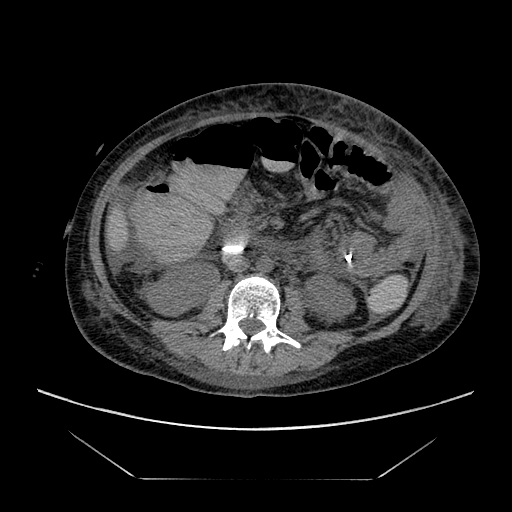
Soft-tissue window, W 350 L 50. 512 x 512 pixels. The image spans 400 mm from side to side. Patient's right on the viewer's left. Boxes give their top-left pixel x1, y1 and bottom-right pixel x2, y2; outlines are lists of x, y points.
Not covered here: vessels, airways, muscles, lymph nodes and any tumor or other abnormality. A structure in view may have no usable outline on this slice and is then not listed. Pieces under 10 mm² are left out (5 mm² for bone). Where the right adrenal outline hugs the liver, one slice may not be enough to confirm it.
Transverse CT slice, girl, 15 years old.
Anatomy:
| Structure | Location |
|---|---|
| Liver | x1=105 y1=203 x2=127 y2=253; 5.8 cm² |
| Large intestine | outline [262, 116, 284, 116, 301, 126, 303, 139, 297, 163, 285, 171, 253, 165, 225, 205, 204, 246, 189, 259, 166, 264, 143, 253, 137, 246, 128, 208, 143, 181, 168, 163, 172, 142, 212, 124, 229, 122, 240, 126]; x1=366 y1=272 x2=409 y2=314; 91.6 cm² |
| Right kidney | outline [192, 262, 214, 264, 219, 274, 218, 285, 200, 306, 175, 318, 156, 312, 143, 295, 144, 286, 157, 281, 165, 271]; 18.0 cm² |
| Duodenum | outline [224, 227, 236, 227, 259, 236, 282, 240, 301, 240, 318, 236, 325, 245, 329, 257, 324, 268, 320, 269, 284, 261, 268, 255, 230, 254, 217, 256, 210, 251, 210, 241, 213, 234]; 17.7 cm² |
| Small intestine | x1=219 y1=177 x2=267 y2=230; outline [311, 123, 326, 126, 380, 155, 400, 175, 417, 201, 424, 223, 423, 238, 406, 261, 381, 277, 345, 279, 326, 270, 331, 262, 332, 243, 346, 230, 358, 229, 372, 234, 381, 248, 388, 244, 392, 234, 370, 223, 364, 213, 372, 210, 385, 216, 389, 204, 380, 194, 352, 187, 339, 189, 320, 199, 308, 199, 302, 194, 298, 164, 306, 129]; 73.4 cm² |
| Left kidney | x1=303 y1=275 x2=356 y2=318; 11.1 cm² |
| Bones | outline [254, 276, 263, 278, 275, 287, 279, 298, 275, 325, 281, 333, 297, 342, 298, 347, 281, 341, 266, 350, 260, 340, 252, 338, 266, 327, 262, 320, 254, 314, 250, 317, 243, 317, 238, 322, 238, 326, 245, 337, 240, 339, 236, 345, 228, 349, 224, 348, 226, 337, 220, 330, 227, 320, 230, 295, 239, 282] |
| Skin surface | outline [267, 82, 316, 86, 360, 100, 398, 122, 432, 154, 457, 189, 475, 230, 479, 276, 471, 304, 457, 328, 427, 355, 366, 381, 330, 391, 291, 397, 232, 397, 193, 391, 130, 371, 97, 351, 83, 336, 72, 315, 64, 269, 65, 237, 78, 200, 104, 156, 152, 118, 202, 94] |